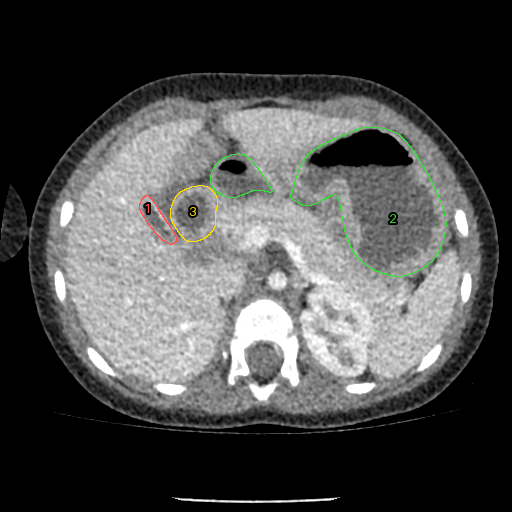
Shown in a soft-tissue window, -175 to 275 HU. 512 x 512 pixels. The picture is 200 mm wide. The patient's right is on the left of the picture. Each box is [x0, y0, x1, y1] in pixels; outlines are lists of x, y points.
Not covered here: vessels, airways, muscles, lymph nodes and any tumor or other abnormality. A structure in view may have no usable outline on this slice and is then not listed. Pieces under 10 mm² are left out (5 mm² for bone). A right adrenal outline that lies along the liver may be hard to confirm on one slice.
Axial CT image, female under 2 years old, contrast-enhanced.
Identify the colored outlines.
1: gallbladder
2: stomach
3: duodenum
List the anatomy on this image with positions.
Liver at outline 192,118 201,118 203,125 178,152 166,184 145,193 139,199 137,209 153,234 180,261 199,264 228,259 236,262 243,271 244,287 237,296 221,298 218,344 201,372 177,381 136,377 120,371 100,353 78,316 66,278 70,225 82,191 124,144 154,126; outline 248,107 296,108 366,123 310,149 299,162 288,192 282,196 244,147 220,122 219,116 223,111. Gallbladder: outline 145,195 148,195 153,200 173,230 176,236 176,241 174,243 169,244 162,240 153,231 143,217 139,209 139,203. Duodenum at outline 197,185 209,187 217,197 215,226 210,234 203,239 188,241 179,234 172,223 170,208 175,196 180,191. The large intestine is at outline 207,129 214,130 220,136 228,150 227,152 217,158 210,166 207,173 202,177 179,185 174,185 172,182 172,176 180,152 196,135. Stomach: outline 237,153 244,154 251,159 269,184 272,190 271,192 253,190 237,197 227,197 214,190 210,182 210,175 214,165 222,158; outline 361,127 385,128 399,134 418,157 441,202 446,226 440,249 431,262 413,273 388,275 367,266 354,254 344,231 336,195 311,205 302,205 290,197 298,169 308,153. Pancreas at outline 262,195 283,198 309,212 367,268 388,277 407,280 410,292 403,307 376,330 368,307 319,272 277,227 259,225 237,237 227,235 219,227 216,218 223,206. Right adrenal gland at [218, 297, 229, 339]. Spinal canal: outline 259,341 272,343 276,345 280,351 281,360 279,366 272,373 257,373 250,367 248,363 247,350 252,344. The left kidney is at outline 320,285 346,292 369,313 371,331 367,363 363,372 357,376 342,377 330,371 314,357 306,343 300,314 310,307 307,301 308,291. Small intestine at outline 334,197 337,205 341,230 345,244 319,218 315,212 317,206. Spleen at outline 450,250 458,257 459,283 455,304 442,336 409,368 392,377 378,377 370,361 374,338 396,316 406,312 412,296 438,258. Bones at [54, 271, 65, 300]; [60, 201, 73, 226]; [87, 348, 115, 375]; [155, 383, 185, 395]; outline 259,299 267,299 281,306 292,321 291,331 287,335 289,337 295,335 298,344 295,363 299,381 296,385 292,385 289,379 281,374 284,362 281,347 273,341 262,339 255,340 244,349 244,359 249,370 247,375 235,376 232,384 228,381 232,366 230,342 235,336 236,320 247,306; [250, 383, 276, 400]; [346, 383, 374, 393]; [418, 344, 441, 370]; [455, 210, 468, 235]; [460, 272, 471, 301]. Skin surface: outline 202,72 333,74 375,82 419,107 467,160 487,196 495,221 498,255 493,301 487,327 474,354 451,383 432,400 411,411 335,431 309,431 273,425 218,432 179,431 140,421 106,406 76,380 59,358 40,321 26,268 16,259 1,259 4,213 1,209 33,196 74,140 119,99 155,80.